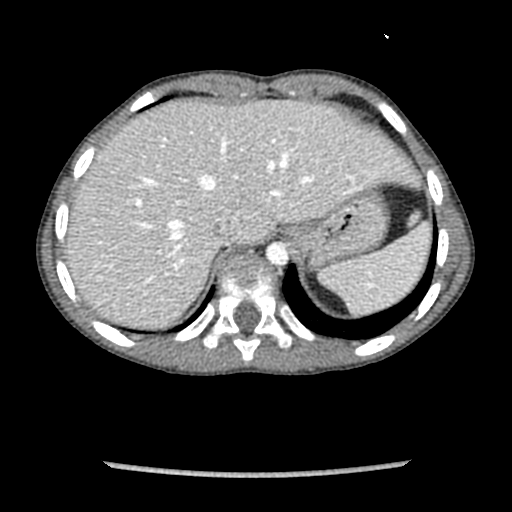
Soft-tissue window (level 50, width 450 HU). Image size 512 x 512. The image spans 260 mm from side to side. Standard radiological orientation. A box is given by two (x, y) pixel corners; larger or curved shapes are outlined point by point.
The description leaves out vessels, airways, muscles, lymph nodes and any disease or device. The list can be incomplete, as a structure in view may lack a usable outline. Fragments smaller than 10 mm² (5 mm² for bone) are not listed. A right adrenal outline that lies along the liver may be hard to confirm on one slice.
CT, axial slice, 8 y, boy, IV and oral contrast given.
Anatomy:
- Vertebral canal: (233, 302)-(260, 330)
- Left lung: outline (430, 264) (432, 269) (429, 285) (418, 303) (390, 327) (369, 337) (329, 335) (308, 327) (293, 311) (282, 287) (286, 273) (292, 266) (301, 289) (320, 312) (335, 320) (360, 320) (389, 310) (401, 303) (418, 286)
- Liver: outline (188, 97) (287, 99) (333, 104) (374, 126) (395, 142) (417, 167) (419, 187) (415, 189) (383, 182) (361, 188) (318, 217) (279, 223) (271, 236) (261, 243) (221, 249) (198, 296) (179, 319) (164, 329) (141, 329) (114, 323) (88, 306) (72, 279) (67, 232) (74, 197) (94, 158) (120, 128) (157, 104)
- Spleen: outline (416, 209) (425, 212) (430, 229) (427, 259) (419, 278) (397, 301) (381, 309) (353, 316) (348, 304) (319, 282) (318, 273) (335, 264) (387, 248) (404, 232) (409, 217)
- Stomach: outline (372, 188) (381, 188) (389, 202) (390, 222) (383, 243) (366, 253) (311, 270) (301, 258) (286, 229) (317, 220) (349, 197)
- Bone: (55, 204)-(68, 239); (57, 262)-(76, 299); (74, 148)-(93, 178); outline (94, 322) (103, 323) (116, 329) (126, 338) (132, 341) (133, 344) (131, 346) (121, 346) (114, 343) (96, 331) (93, 323); (131, 92)-(154, 110); outline (209, 304) (213, 307) (214, 312) (211, 319) (204, 328) (196, 336) (190, 339) (176, 339) (177, 335) (195, 321); outline (232, 279) (234, 280) (232, 283) (243, 294) (245, 289) (252, 291) (256, 289) (259, 286) (258, 283) (260, 280) (262, 282) (265, 281) (270, 287) (264, 292) (269, 293) (275, 302) (273, 312) (275, 320) (283, 332) (291, 337) (291, 342) (287, 347) (280, 346) (278, 337) (272, 333) (255, 332) (254, 330) (262, 314) (259, 306) (247, 292) (233, 309) (232, 313) (232, 318) (238, 330) (235, 333) (222, 332) (217, 334) (217, 344) (215, 347) (210, 348) (204, 344) (203, 341) (205, 338) (216, 335) (214, 326) (220, 317) (219, 301) (221, 298) (232, 293) (224, 288) (223, 283); (234, 339)-(259, 360); outline (284, 306) (286, 306) (293, 316) (309, 331) (313, 336) (311, 339) (300, 337) (291, 329) (280, 314) (280, 309); outline (382, 336) (393, 336) (394, 338) (387, 347) (374, 353) (368, 355) (358, 355) (355, 352) (356, 349) (361, 345) (365, 344) (370, 340); (379, 104)-(405, 132); (416, 283)-(440, 319); (427, 170)-(442, 204); (437, 229)-(448, 265)
- Body surface (skin): outline (300, 69) (336, 71) (375, 86) (398, 106) (437, 156) (463, 206) (474, 244) (471, 275) (450, 310) (419, 338) (384, 359) (351, 369) (308, 375) (170, 373) (119, 357) (75, 329) (56, 308) (42, 283) (36, 260) (36, 239) (52, 187) (82, 139) (139, 89) (169, 75) (195, 70) (272, 74)